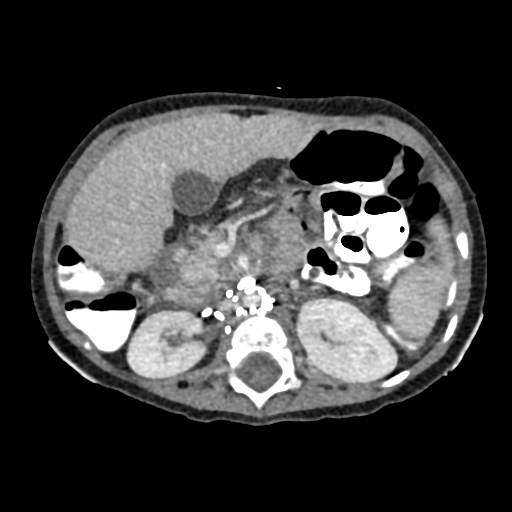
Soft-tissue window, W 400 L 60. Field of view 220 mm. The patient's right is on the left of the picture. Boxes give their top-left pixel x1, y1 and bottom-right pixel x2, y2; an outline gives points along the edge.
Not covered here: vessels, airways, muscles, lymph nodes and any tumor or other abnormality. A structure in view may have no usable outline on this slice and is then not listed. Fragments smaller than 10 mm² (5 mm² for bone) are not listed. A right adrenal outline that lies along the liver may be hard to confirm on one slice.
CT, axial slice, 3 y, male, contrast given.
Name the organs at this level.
Spinal canal, liver, gallbladder, spleen, pancreas, duodenum, small intestine, large intestine, right kidney and left kidney.
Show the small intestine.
Outline [281, 181, 318, 189, 341, 187, 362, 196, 387, 195, 400, 202, 409, 223, 407, 239, 394, 252, 368, 260, 366, 272, 370, 292, 367, 295, 352, 296, 321, 284, 295, 277, 276, 277, 272, 273, 262, 224, 280, 199, 275, 185].
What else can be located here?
Spinal canal: x1=240 y1=352 x2=282 y2=391
Liver: outline [206, 114, 234, 114, 247, 118, 283, 115, 306, 120, 312, 127, 289, 154, 259, 157, 221, 180, 200, 167, 178, 168, 169, 180, 171, 215, 162, 228, 161, 247, 146, 267, 112, 269, 66, 240, 64, 223, 68, 208, 84, 180, 111, 149, 149, 126]
Gallbladder: x1=170 y1=168 x2=219 y2=215
Spleen: outline [434, 216, 439, 216, 449, 231, 454, 255, 453, 270, 428, 335, 422, 340, 411, 340, 399, 333, 390, 319, 389, 295, 396, 279, 402, 273, 434, 259, 434, 244, 428, 231, 428, 224]
Pancreas: outline [215, 229, 220, 230, 224, 235, 224, 239, 217, 242, 214, 245, 212, 251, 213, 255, 218, 260, 217, 277, 192, 284, 186, 283, 180, 274, 180, 265, 196, 245, 208, 233]
Duodenum: outline [183, 244, 189, 251, 178, 265, 178, 274, 182, 281, 188, 286, 193, 286, 205, 282, 213, 282, 215, 285, 214, 291, 209, 300, 201, 305, 183, 305, 172, 301, 166, 295, 166, 286, 173, 270, 171, 259, 177, 249]
Large intestine: outline [62, 243, 109, 270, 124, 273, 134, 289, 137, 296, 136, 319, 127, 340, 119, 349, 101, 352, 90, 338, 66, 318, 60, 305, 55, 277, 55, 254]; outline [320, 123, 379, 128, 415, 146, 426, 160, 424, 175, 439, 191, 440, 207, 427, 221, 419, 222, 389, 194, 364, 195, 344, 186, 310, 186, 302, 182, 290, 171, 288, 158]; outline [413, 235, 421, 236, 430, 241, 433, 248, 433, 257, 402, 270, 394, 278, 388, 289, 384, 289, 374, 283, 368, 275, 368, 264, 370, 260, 373, 258, 384, 258, 390, 256, 400, 249]; outline [379, 320, 389, 323, 401, 337, 407, 340, 413, 342, 424, 342, 427, 340, 424, 348, 417, 354, 409, 356, 384, 332, 378, 323]; x1=442 y1=275 x2=457 y2=311
Right kidney: outline [161, 310, 185, 311, 196, 315, 202, 323, 200, 332, 187, 334, 166, 330, 163, 336, 170, 345, 190, 339, 202, 339, 206, 344, 205, 351, 195, 364, 180, 373, 164, 378, 144, 377, 128, 364, 127, 349, 140, 324, 148, 316]
Left kidney: outline [317, 298, 340, 300, 360, 310, 394, 348, 397, 354, 395, 367, 376, 379, 352, 382, 335, 377, 314, 365, 300, 340, 296, 321, 301, 306]
Bones: outline [257, 315, 274, 320, 281, 328, 286, 338, 284, 346, 291, 353, 293, 374, 299, 382, 297, 386, 272, 394, 259, 407, 246, 394, 234, 389, 230, 383, 231, 375, 254, 391, 262, 393, 279, 379, 282, 374, 281, 366, 269, 352, 263, 350, 249, 352, 233, 368, 226, 357, 227, 351, 232, 348, 231, 341, 236, 329, 242, 322]; x1=383 y1=371 x2=409 y2=386; x1=444 y1=316 x2=457 y2=341; x1=456 y1=232 x2=467 y2=257
Skin surface: outline [186, 92, 377, 97, 406, 109, 434, 134, 473, 192, 483, 225, 487, 258, 485, 298, 479, 326, 464, 355, 447, 374, 409, 398, 364, 415, 252, 425, 195, 420, 144, 403, 91, 381, 57, 354, 41, 325, 31, 290, 32, 251, 46, 196, 73, 150, 109, 114, 140, 100]